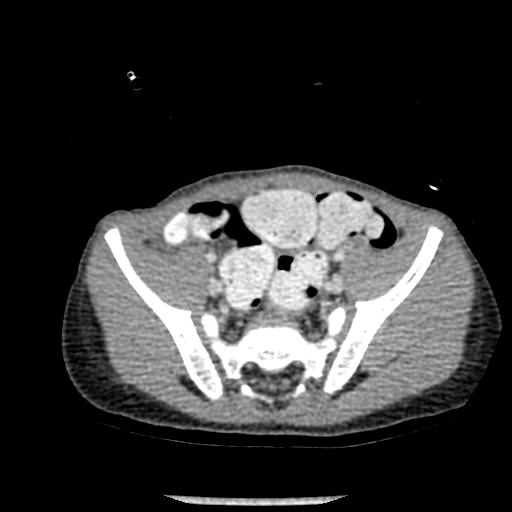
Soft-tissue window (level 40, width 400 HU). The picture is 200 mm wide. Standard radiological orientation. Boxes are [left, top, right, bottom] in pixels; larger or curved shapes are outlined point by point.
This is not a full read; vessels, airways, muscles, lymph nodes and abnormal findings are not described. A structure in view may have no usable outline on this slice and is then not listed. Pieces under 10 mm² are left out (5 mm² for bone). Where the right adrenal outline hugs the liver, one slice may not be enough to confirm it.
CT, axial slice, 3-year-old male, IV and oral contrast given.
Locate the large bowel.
Outline 271,187 294,187 306,191 356,190 394,218 401,240 387,251 367,249 355,238 340,243 330,256 321,300 307,315 295,316 265,307 250,312 236,311 228,303 222,288 216,247 207,243 170,246 162,238 162,228 175,213 192,202 211,197 235,200.
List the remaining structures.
- Bone: outline 114,228 119,232 121,244 131,267 145,285 163,302 174,308 190,312 189,316 196,333 221,384 221,394 217,398 213,399 207,395 191,378 169,330 122,271 105,238 107,232; [201, 314, 217, 337]; outline 266,327 291,328 306,342 314,345 331,338 335,347 325,355 321,375 305,377 307,369 305,364 301,360 293,359 276,369 266,369 257,362 249,360 238,369 239,377 229,377 222,359 212,347 213,340 218,340 226,346 236,346 251,330; [241, 385, 251, 395]; [294, 384, 304, 397]; outline 431,227 440,230 442,235 422,276 380,324 347,380 339,388 331,392 325,391 324,387 330,370 356,314 356,302 378,298 394,287 411,267; [328, 308, 345, 335]
- Body surface (skin): outline 283,165 311,166 345,176 433,208 453,222 479,262 499,313 495,343 469,395 456,407 439,415 377,431 323,439 174,430 118,417 89,403 77,391 66,371 61,350 61,327 82,252 100,221 114,212 150,204 215,174